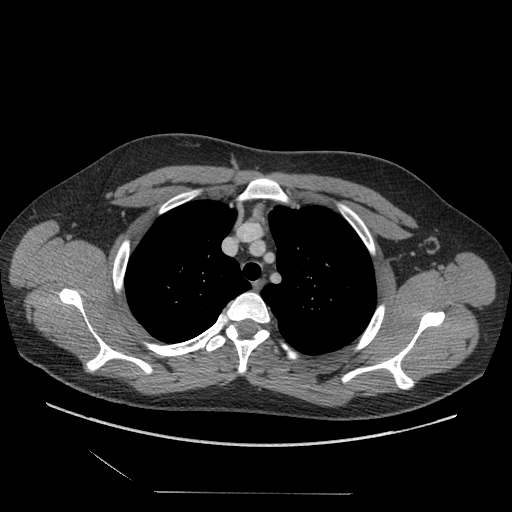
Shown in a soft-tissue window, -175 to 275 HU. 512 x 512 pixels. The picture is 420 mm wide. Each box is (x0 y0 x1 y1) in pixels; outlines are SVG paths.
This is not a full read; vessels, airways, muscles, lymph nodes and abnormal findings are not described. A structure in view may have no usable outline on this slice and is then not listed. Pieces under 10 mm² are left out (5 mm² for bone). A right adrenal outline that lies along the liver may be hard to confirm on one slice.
Axial CT image, boy aged 15, with intravenous and oral contrast.
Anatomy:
- Right lung: outline M198 200L219 202L235 212L233 224L219 246L239 265L240 270L247 264H256L259 275L248 280L249 288L230 299L206 329L183 341H163L134 316L126 296V269L142 239L163 214Z; area 83.3 cm²
- Vertebral canal: (237 319 256 336)
- Thymus: outline M259 202H262L264 204L266 219L265 224L256 218H249L243 220L252 214Z; area 1.6 cm²
- Esophagus: (252 278 265 290)
- Left lung: outline M310 206H322L334 212L351 227L369 255L375 280V306L363 330L338 349L324 353H303L293 347L280 332L278 318L261 294L265 286L282 280L276 266L278 248L270 228V213L276 208L300 210Z; area 84.9 cm²
- Bone: outline M64 288L72 289L78 293L82 301V307L85 317L76 306L73 304L64 303L60 299L59 293Z; outline M88 324L96 335L111 349L126 356L137 358L145 362L151 368V371L147 373L135 362L123 358H110L99 367L91 370L87 364L95 358L100 352V344L88 327Z; outline M125 241L128 243L129 251L127 261L125 264V269L123 272L121 285L117 289L114 285L113 278L114 261L118 251Z; outline M246 293L256 294L261 299L269 317L268 321L262 322L249 318L236 320L228 317L215 334L216 336L224 338V342L210 351L204 346L180 355L168 356L155 352L147 345L168 346L195 338L214 325L220 315L227 317V312L233 302Z; outline M183 189L198 190L199 193L186 201L160 212L161 207Z; outline M230 325H232L235 328L237 332L236 338L240 341L253 340L255 338L254 336L260 330H266L269 334L250 352L247 357L246 368L242 372L238 369L240 364V358L238 355L236 345L228 337L226 333V330Z; (239 178 286 201); (283 345 287 349); (289 352 295 358); outline M336 202H343L362 220L371 236L374 246L373 251H371L368 248L355 228L341 213L335 203Z; outline M428 312H443L444 318L440 324L436 326H428L422 330L413 345L400 361V368L412 381V385L407 388L400 387L396 383L394 375L387 368H376L364 371L356 374L347 381L342 380V378L349 372L359 368L374 366L396 356L410 343L418 330L422 316Z; outline M381 306L384 309L383 317L376 334L366 345L361 348H358L360 340L375 312Z
- Body surface (skin): outline M167 133L198 134L263 150H337L367 154L392 162L422 180L490 233L511 261L510 290L503 318L481 374L448 397L417 411L387 419L344 423L257 413H172L140 409L75 391L27 361L16 344L2 295L1 234L36 198L105 154L132 140Z